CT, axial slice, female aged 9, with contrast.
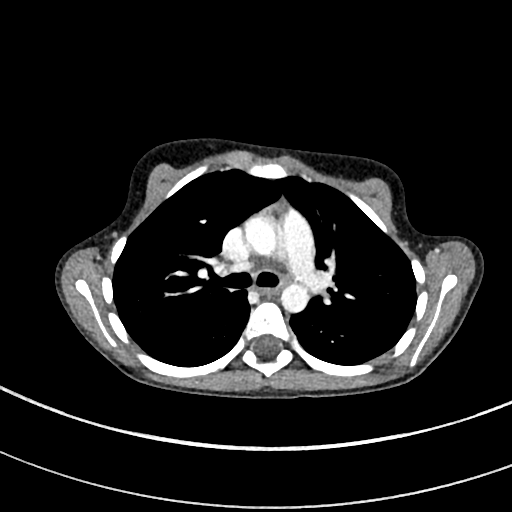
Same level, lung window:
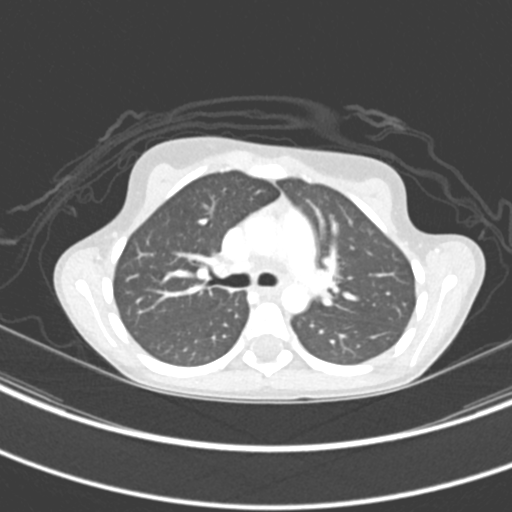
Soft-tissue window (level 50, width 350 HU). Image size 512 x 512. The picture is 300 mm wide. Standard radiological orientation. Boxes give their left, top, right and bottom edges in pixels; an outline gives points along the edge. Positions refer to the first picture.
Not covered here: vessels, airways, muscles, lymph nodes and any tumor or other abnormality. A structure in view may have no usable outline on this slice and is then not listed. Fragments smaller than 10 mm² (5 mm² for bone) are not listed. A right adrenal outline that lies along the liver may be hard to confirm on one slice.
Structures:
| Structure | Location |
|---|---|
| Right lung | outline (229, 170) (240, 170) (269, 181) (271, 202) (230, 228) (223, 236) (217, 253) (209, 257) (192, 257) (202, 263) (196, 276) (204, 282) (212, 276) (224, 278) (241, 273) (249, 276) (251, 282) (244, 288) (249, 315) (233, 346) (220, 357) (202, 365) (166, 363) (145, 351) (122, 322) (114, 300) (114, 270) (129, 236) (161, 204) (193, 180) with a hole (177, 269) (186, 271) (189, 275) (169, 275) with a hole (199, 284) (203, 285) (200, 290) (191, 294) (184, 292) |
| Spinal canal | outline (263, 334) (273, 335) (278, 338) (281, 342) (281, 348) (279, 353) (271, 359) (260, 358) (256, 355) (254, 351) (253, 346) (255, 339) |
| Thymus | left=257, top=197, right=288, bottom=214 |
| Esophagus | left=258, top=288, right=281, bottom=299 |
| Left lung | outline (288, 177) (324, 184) (342, 193) (397, 245) (409, 261) (415, 279) (413, 313) (398, 340) (375, 357) (351, 365) (325, 361) (302, 346) (290, 325) (292, 316) (303, 311) (313, 298) (319, 297) (329, 305) (329, 290) (335, 292) (338, 288) (334, 280) (334, 254) (332, 252) (323, 260) (324, 268) (319, 268) (310, 223) (283, 195) (277, 198) (274, 182) |
| Bones | outline (79, 279) (82, 279) (87, 284) (101, 323) (108, 335) (115, 342) (116, 344) (114, 346) (108, 341) (104, 335) (90, 303) (77, 290) (75, 283); left=102, top=278, right=112, bottom=303; outline (110, 313) (115, 314) (121, 322) (126, 333) (126, 342) (119, 338) (111, 326) (108, 317); left=111, top=237, right=125, bottom=262; outline (241, 338) (243, 340) (242, 348) (223, 367) (201, 375) (176, 377) (160, 374) (147, 367) (138, 356) (145, 355) (159, 362) (172, 366) (182, 368) (193, 368) (204, 366) (221, 358) (227, 354) (238, 343); outline (200, 167) (204, 167) (205, 169) (199, 175) (191, 179) (173, 193) (167, 196) (169, 191) (182, 178); outline (248, 350) (251, 351) (255, 356) (255, 362) (257, 364) (275, 363) (277, 361) (279, 353) (282, 350) (289, 351) (291, 354) (291, 359) (285, 365) (273, 372) (269, 376) (267, 376) (263, 372) (252, 367) (244, 361) (243, 356); outline (263, 303) (272, 303) (277, 306) (288, 334) (287, 339) (277, 337) (271, 333) (263, 333) (248, 338) (246, 330) (251, 315) (253, 311); outline (269, 164) (276, 164) (280, 166) (285, 172) (285, 174) (280, 177) (265, 177) (255, 175) (250, 171) (254, 166) (264, 166); outline (294, 340) (300, 348) (306, 353) (324, 362) (340, 366) (368, 365) (371, 367) (371, 369) (366, 373) (352, 376) (328, 374) (312, 367) (294, 347); outline (351, 195) (361, 200) (375, 213) (385, 226) (385, 230) (383, 230) (377, 225) (356, 204) (352, 199); left=394, top=328, right=415, bottom=355; outline (451, 274) (457, 278) (457, 281) (455, 285) (449, 289) (444, 295) (439, 307) (439, 312) (435, 323) (419, 351) (415, 363) (411, 365) (411, 361) (415, 351) (434, 318) (438, 302) (440, 299) (442, 282) (446, 276); left=412, top=260, right=424, bottom=282; left=416, top=292, right=427, bottom=319 |
| Skin surface | outline (190, 138) (221, 138) (353, 155) (388, 167) (401, 183) (407, 214) (419, 230) (464, 238) (481, 255) (481, 281) (449, 343) (422, 373) (405, 385) (381, 393) (339, 399) (232, 399) (179, 395) (151, 389) (123, 373) (83, 336) (69, 317) (56, 290) (56, 268) (72, 247) (118, 215) (134, 168) (147, 152) (167, 142) |